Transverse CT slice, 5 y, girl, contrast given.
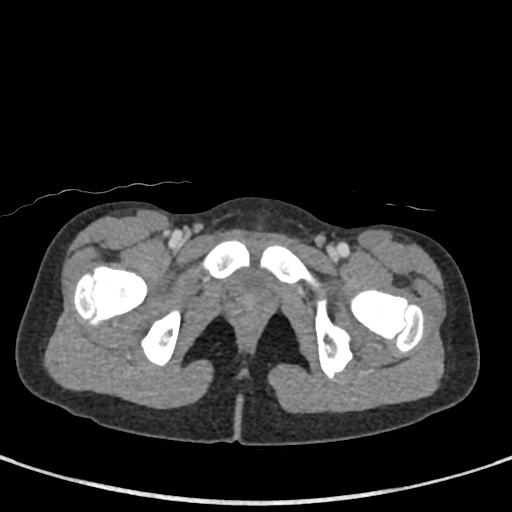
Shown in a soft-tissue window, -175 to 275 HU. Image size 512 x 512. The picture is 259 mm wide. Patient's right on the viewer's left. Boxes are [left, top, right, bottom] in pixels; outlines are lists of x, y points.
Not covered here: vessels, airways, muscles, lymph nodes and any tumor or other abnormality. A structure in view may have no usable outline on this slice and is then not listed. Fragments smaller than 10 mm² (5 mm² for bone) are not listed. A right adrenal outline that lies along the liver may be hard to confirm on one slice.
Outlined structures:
Urinary bladder: [228, 267, 276, 302]. Right proximal femur at outline 98,266 112,267 138,274 145,282 147,292 143,301 133,309 92,325 78,313 73,297 79,279. Left proximal femur: outline 368,289 399,296 415,303 421,309 423,332 419,341 412,348 406,351 400,350 394,343 396,339 394,337 388,339 378,335 353,316 350,310 351,299. Other bones at [142, 311, 179, 365]; [204, 241, 249, 277]; [261, 246, 311, 283]; [316, 301, 351, 376]. Outer skin contour at outline 248,197 287,202 342,226 387,224 408,228 443,247 465,282 479,346 477,377 467,395 444,411 384,435 334,445 256,449 229,443 160,441 121,433 68,413 40,399 26,387 16,365 19,325 42,258 55,235 68,221 92,206 116,200 143,201 176,212 196,212.